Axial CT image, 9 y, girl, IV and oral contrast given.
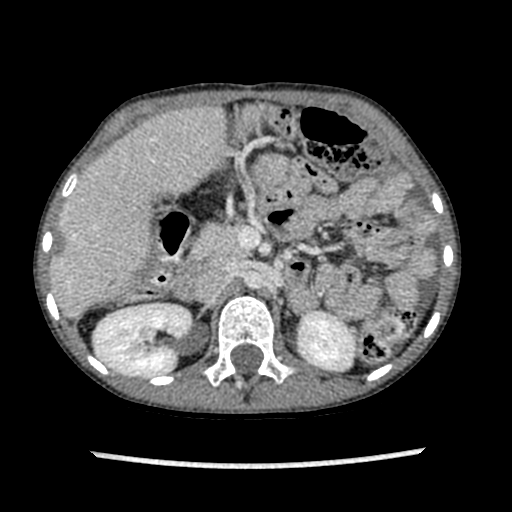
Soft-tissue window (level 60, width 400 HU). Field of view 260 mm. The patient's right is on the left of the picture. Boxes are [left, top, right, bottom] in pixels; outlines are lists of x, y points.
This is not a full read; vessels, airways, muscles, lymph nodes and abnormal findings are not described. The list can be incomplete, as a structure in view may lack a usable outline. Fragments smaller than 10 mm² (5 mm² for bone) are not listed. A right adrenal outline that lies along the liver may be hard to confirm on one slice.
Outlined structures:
- Spinal canal: outline 243,344 252,344 256,346 260,350 262,355 262,359 259,366 255,370 245,373 238,370 234,366 230,358 231,350 234,347
- Liver: outline 215,105 222,105 226,111 226,158 188,192 163,193 155,199 151,207 152,256 143,278 125,295 99,301 76,319 65,317 54,296 49,262 64,247 59,220 80,177 111,145 146,120 170,110; outline 255,102 262,103 261,118 253,130 245,138 237,143 234,141 231,131 232,117 234,111 236,108
- Pancreas: outline 211,221 221,223 240,223 241,226 236,233 236,241 241,249 251,253 249,257 228,265 214,265 193,255 190,251 198,232 206,223
- Duodenum: outline 187,257 200,261 207,266 193,280 194,300 192,302 187,302 178,299 174,297 170,292 176,271 181,262; outline 295,256 302,256 311,262 309,277 305,283 296,283 288,280 284,272 284,264 290,258
- Small intestine: outline 267,151 290,158 300,154 332,177 340,192 355,181 382,174 394,163 409,172 413,184 403,201 417,200 432,213 436,231 425,239 423,246 434,249 438,260 435,272 419,280 419,301 415,308 396,303 384,295 373,311 359,321 318,307 298,316 292,311 286,289 292,285 310,284 316,268 323,263 357,266 364,282 369,285 381,284 388,269 360,257 331,220 319,225 304,240 279,241 260,216 251,174 255,158
- Large intestine: outline 167,204 183,206 192,217 192,226 165,295 160,299 125,302 123,299 141,286 154,266 157,257 155,214 159,207; outline 290,104 317,105 350,116 383,144 391,155 391,163 379,173 351,181 332,175 307,157 293,139 279,135 272,129 268,110 273,106; outline 389,306 400,306 408,310 416,310 417,325 412,334 389,359 374,364 365,363 357,357 362,328 366,320 373,313
- Right kidney: outline 155,302 177,304 186,310 191,320 191,328 183,338 175,338 162,331 157,331 153,337 158,344 169,346 179,356 174,368 163,375 131,377 105,365 93,348 92,337 96,325 118,310
- Left kidney: outline 315,310 338,319 351,334 354,344 354,356 349,369 334,372 318,368 309,364 300,355 296,344 298,327 302,318 307,313
- Skeleton: [42, 232, 52, 251]; [46, 293, 58, 319]; [62, 175, 76, 196]; [88, 356, 107, 374]; [150, 375, 173, 385]; outline 245,296 254,298 265,306 273,324 271,342 273,355 292,371 281,382 271,376 260,374 258,369 264,358 261,348 254,343 243,341 229,352 229,359 235,371 221,379 218,384 213,385 204,372 219,358 219,323 222,311 233,299; [367, 364, 391, 380]; [424, 312, 439, 337]; [432, 193, 442, 213]; [443, 245, 453, 266]
- Outer skin contour: outline 205,82 300,82 358,92 377,102 400,123 437,174 451,202 459,232 461,269 457,294 445,326 431,348 407,373 384,390 347,405 298,413 207,414 160,409 127,401 101,387 74,364 50,331 36,295 33,257 40,218 59,176 104,118 120,104 147,92